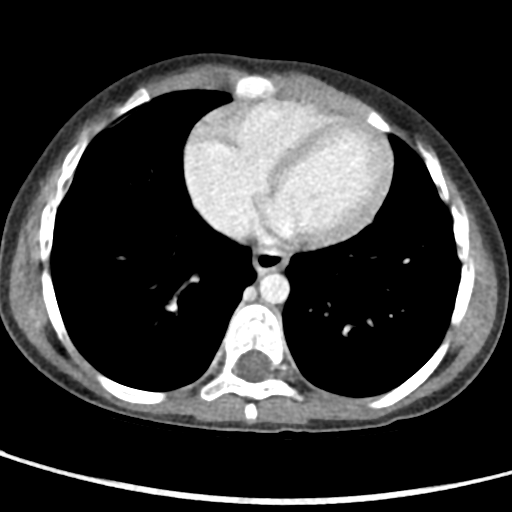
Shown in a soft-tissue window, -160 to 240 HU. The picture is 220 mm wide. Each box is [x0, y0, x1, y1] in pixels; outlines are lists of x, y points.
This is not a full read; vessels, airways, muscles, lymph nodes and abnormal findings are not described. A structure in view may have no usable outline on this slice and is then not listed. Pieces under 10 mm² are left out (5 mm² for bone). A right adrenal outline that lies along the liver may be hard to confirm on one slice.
Axial CT image, female, 6 years old, with contrast.
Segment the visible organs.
| Label | Position |
|---|---|
| Right lung | outline 178,92 217,92 226,96 206,111 187,133 181,147 181,175 191,209 201,221 214,233 249,251 249,265 254,278 241,291 223,336 203,372 178,387 155,391 132,387 109,377 76,346 62,317 54,288 52,248 58,212 90,145 99,135 157,98 with a hole 195,269 202,278 197,286 189,286 180,296 179,315 161,311 159,308 165,299 |
| Heart | outline 247,100 282,100 320,106 360,119 381,133 391,152 391,176 381,203 363,226 333,243 292,248 233,239 204,218 186,184 186,145 195,127 206,116 |
| Vertebral canal | outline 248,352 258,352 267,358 270,369 267,376 263,379 258,381 248,381 239,374 238,362 240,358 |
| Esophagus | outline 257,248 268,248 285,252 288,256 287,261 283,266 277,269 257,269 253,262 253,253 |
| Left lung | outline 393,137 421,161 443,205 459,263 457,288 439,344 420,367 394,387 380,393 346,395 313,383 300,370 292,354 284,331 284,309 292,292 286,271 297,254 311,254 342,244 375,221 394,178 396,155 391,141 with a hole 327,299 332,307 330,318 325,321 321,313 with a hole 347,321 358,327 345,340 339,329 |
| Bone | outline 53,199 55,199 57,204 55,206 51,245 46,257 42,258 40,254 41,247 39,239 42,212; outline 44,273 47,274 51,282 55,301 63,325 64,332 61,334 61,337 54,327 45,305 42,284 42,276; outline 84,142 85,145 83,150 71,174 61,185 58,186 57,181 62,173 62,167 66,157 76,146 77,149 75,152 77,153; outline 99,377 106,378 129,388 159,393 162,394 163,397 160,401 156,403 147,404 130,402 114,395 107,390 103,386; outline 142,90 146,92 148,99 123,112 120,112 120,110 130,101 133,101 138,98 142,94; outline 253,304 267,308 278,321 283,342 281,359 275,364 267,354 252,346 238,356 230,371 236,377 250,383 270,379 279,380 294,393 292,395 272,394 258,399 229,391 210,400 204,399 201,396 203,388 223,372 227,354 225,339 237,310; outline 249,77 262,78 267,80 271,84 272,89 270,91 265,90 261,94 252,97 248,95 239,94 237,92 237,86 239,81; [245, 404, 256, 418]; [368, 112, 388, 131]; outline 445,344 447,344 447,347 441,359 431,373 417,387 390,405 383,407 374,407 371,405 372,403 389,394 409,379; outline 422,151 428,153 436,160 447,188 447,198 443,196 441,187 434,181 427,165 427,159; outline 453,207 460,214 463,212 463,209 467,218 467,259 464,259 462,255 462,247 457,242 455,237 455,219 452,213; outline 464,265 466,265 468,269 471,267 473,270 473,285 465,313 457,323 454,323 452,318 456,306 456,298 462,278 462,269 |
| Body surface (skin) | outline 202,52 300,60 355,75 387,90 414,108 459,155 481,190 510,251 510,315 482,369 452,399 416,417 350,431 248,433 175,426 116,413 75,396 40,372 1,330 1,220 50,139 80,106 116,80 167,58 |